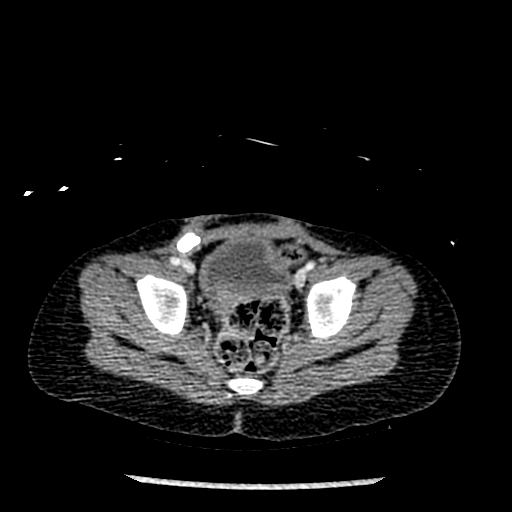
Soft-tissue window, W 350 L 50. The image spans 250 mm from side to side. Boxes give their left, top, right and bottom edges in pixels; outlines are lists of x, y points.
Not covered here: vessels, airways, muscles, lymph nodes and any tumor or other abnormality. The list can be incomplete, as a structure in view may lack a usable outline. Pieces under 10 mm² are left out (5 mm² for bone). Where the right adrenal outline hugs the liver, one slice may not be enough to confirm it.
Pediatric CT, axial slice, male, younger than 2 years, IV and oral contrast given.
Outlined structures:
- Large intestine: outline (263, 295) (287, 297) (291, 314) (289, 329) (285, 336) (278, 337) (260, 327) (256, 327) (250, 333) (228, 333) (221, 328) (219, 308) (223, 298)
- Urinary bladder: outline (242, 237) (264, 239) (273, 246) (278, 262) (291, 278) (291, 287) (288, 290) (267, 293) (213, 293) (202, 287) (200, 271) (206, 258) (225, 242)
- Rectum: outline (257, 328) (271, 334) (280, 341) (279, 357) (273, 367) (260, 375) (238, 375) (224, 371) (213, 352) (214, 342) (218, 333) (221, 331) (233, 335) (249, 335)
- Bones: outline (147, 275) (173, 282) (180, 286) (185, 294) (186, 308) (184, 322) (180, 331) (176, 334) (160, 331) (146, 314) (137, 283); left=229, top=378, right=261, bottom=393; outline (339, 277) (344, 277) (355, 286) (348, 317) (345, 323) (334, 334) (326, 337) (317, 337) (312, 333) (309, 322) (308, 296) (314, 285)
- Skin surface: outline (249, 212) (277, 214) (357, 232) (423, 264) (446, 292) (460, 329) (459, 360) (444, 392) (432, 404) (410, 415) (322, 437) (259, 441) (235, 436) (195, 437) (159, 431) (60, 400) (39, 387) (28, 364) (30, 334) (44, 298) (75, 259) (92, 248) (158, 221) (203, 214)